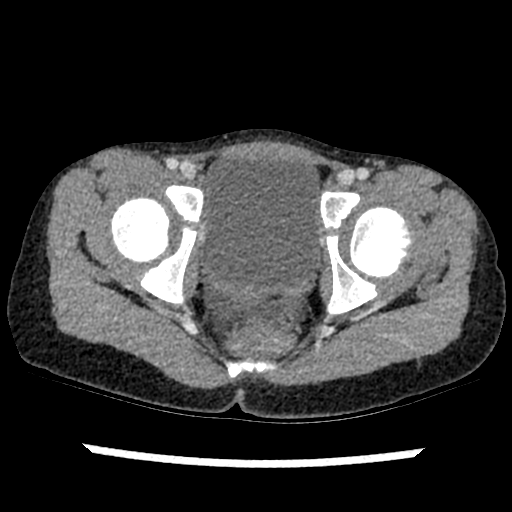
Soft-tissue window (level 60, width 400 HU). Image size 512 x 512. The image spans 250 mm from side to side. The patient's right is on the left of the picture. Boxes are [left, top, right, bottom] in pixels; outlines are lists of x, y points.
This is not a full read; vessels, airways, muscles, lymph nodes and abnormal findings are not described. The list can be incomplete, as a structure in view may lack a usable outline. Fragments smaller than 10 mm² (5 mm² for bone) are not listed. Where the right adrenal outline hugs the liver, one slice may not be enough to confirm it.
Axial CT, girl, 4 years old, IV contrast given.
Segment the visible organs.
| Structure | Location |
|---|---|
| Head of the right femur | outline 137,198 150,198 156,201 161,205 169,220 165,249 156,257 144,262 134,261 124,256 117,248 111,231 112,217 117,208 125,202; area 7.2 cm² |
| Bladder | outline 232,156 291,158 313,164 317,169 319,256 315,274 307,286 285,292 244,292 215,283 202,273 201,242 208,170 215,159; area 35.8 cm² |
| Rectum | [226, 323, 298, 359]; area 5.0 cm² |
| Large bowel | [276, 292, 308, 329]; area 2.4 cm² |
| Head of the left femur | outline 375,207 388,208 399,214 405,221 411,239 406,257 397,270 387,276 375,276 362,271 352,262 350,257 350,245 356,223 363,213; area 8.0 cm² |
| Remaining bones | outline 185,227 195,231 196,234 183,273 181,290 183,299 180,303 174,303 166,301 149,292 140,284 140,282 151,268 158,266 163,260 173,255 178,250 182,239 183,229; [165, 185, 203, 221]; [227, 362, 273, 377]; [320, 191, 359, 228]; outline 328,236 337,236 337,248 342,261 362,279 373,284 377,293 373,298 341,313 330,313 328,311 328,305 333,289 332,265 326,243 326,238 |
| Body surface (skin) | outline 248,129 284,130 340,148 412,160 445,175 475,201 493,232 508,298 493,347 473,372 443,387 366,411 316,419 266,419 238,411 197,413 155,406 65,379 26,360 10,325 8,291 30,216 51,180 73,162 111,146 134,142 183,142 |